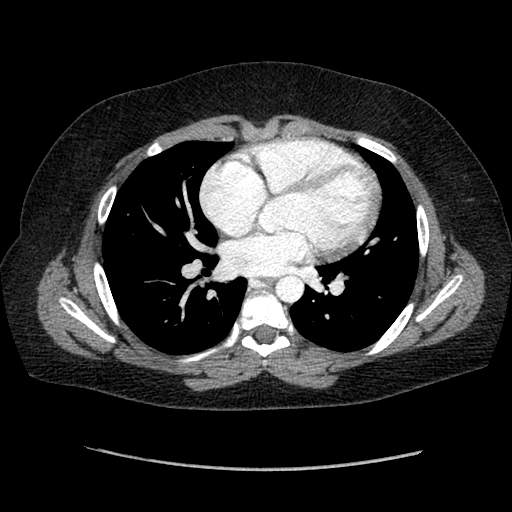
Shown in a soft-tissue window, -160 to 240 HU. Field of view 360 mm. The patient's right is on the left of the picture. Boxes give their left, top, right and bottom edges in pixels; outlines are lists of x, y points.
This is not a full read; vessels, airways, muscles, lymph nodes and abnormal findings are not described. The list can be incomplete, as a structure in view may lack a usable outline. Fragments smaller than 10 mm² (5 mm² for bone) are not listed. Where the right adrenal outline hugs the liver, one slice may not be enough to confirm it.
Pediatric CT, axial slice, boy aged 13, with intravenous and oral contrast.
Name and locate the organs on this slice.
The spinal canal is at left=256, top=325, right=274, bottom=342. Right lung at outline (183, 142) (228, 142) (231, 146) (205, 170) (197, 190) (201, 213) (217, 235) (213, 245) (197, 237) (194, 210) (186, 185) (191, 176) (181, 178) (181, 196) (189, 222) (181, 233) (195, 251) (215, 256) (217, 260) (208, 267) (195, 257) (179, 268) (180, 275) (190, 282) (177, 303) (179, 321) (174, 325) (184, 321) (186, 303) (197, 287) (205, 291) (203, 296) (208, 302) (214, 298) (218, 305) (220, 299) (215, 284) (230, 284) (243, 278) (245, 290) (239, 310) (221, 339) (190, 353) (169, 353) (148, 344) (124, 320) (104, 268) (102, 244) (114, 201) (130, 175) (145, 160) with a hole (175, 195) (182, 204) (181, 210) (173, 202) with a hole (140, 202) (148, 215) (168, 233) (168, 239) (149, 224) with a hole (155, 277) (174, 281) (177, 285) (142, 282); 88.4 cm². The left lung is at outline (359, 148) (384, 158) (397, 171) (409, 195) (415, 213) (417, 269) (409, 296) (389, 326) (368, 345) (342, 351) (305, 337) (294, 324) (290, 309) (307, 289) (324, 296) (340, 296) (350, 276) (340, 270) (325, 282) (325, 276) (318, 268) (339, 262) (358, 250) (366, 256) (381, 239) (373, 232) (382, 211) (384, 192) (378, 173); 55.6 cm². Heart: outline (287, 136) (321, 138) (343, 146) (362, 158) (378, 180) (381, 197) (373, 226) (364, 241) (343, 257) (311, 265) (280, 265) (263, 261) (228, 240) (209, 221) (201, 207) (200, 185) (218, 159) (246, 144); 91.6 cm². Esophagus: left=261, top=277, right=275, bottom=285. Bones at outline (62, 298) (69, 300) (75, 304) (92, 322) (104, 333) (111, 336) (114, 340) (107, 340) (70, 314) (62, 305); outline (97, 264) (100, 266) (105, 275) (107, 285) (115, 305) (117, 318) (116, 323) (110, 317) (104, 307) (96, 287) (94, 279) (94, 268); outline (112, 186) (115, 186) (115, 194) (107, 216) (101, 222) (98, 218) (99, 205) (103, 196); left=148, top=143, right=161, bottom=154; left=187, top=352, right=209, bottom=360; left=226, top=324, right=238, bottom=345; left=242, top=294, right=287, bottom=329; outline (246, 336) (250, 336) (258, 345) (270, 345) (274, 343) (278, 337) (283, 336) (287, 339) (289, 345) (276, 349) (267, 355) (263, 356) (255, 350) (246, 347) (242, 344) (242, 340); outline (360, 138) (371, 140) (383, 146) (394, 156) (395, 159) (392, 161) (375, 151) (361, 145) (358, 142); outline (410, 304) (412, 305) (411, 313) (401, 331) (384, 348) (375, 353) (370, 353) (404, 309); outline (458, 274) (460, 274) (463, 278) (454, 291) (418, 321) (416, 318) (431, 305) (438, 294); left=417, top=206, right=429, bottom=254. Skin surface: outline (260, 61) (311, 64) (406, 90) (432, 105) (471, 149) (497, 192) (511, 239) (510, 294) (487, 361) (473, 371) (376, 401) (249, 411) (161, 407) (91, 389) (49, 383) (35, 377) (26, 367) (12, 332) (1, 294) (0, 261) (18, 234) (26, 192) (49, 149) (75, 119) (106, 98) (217, 66).